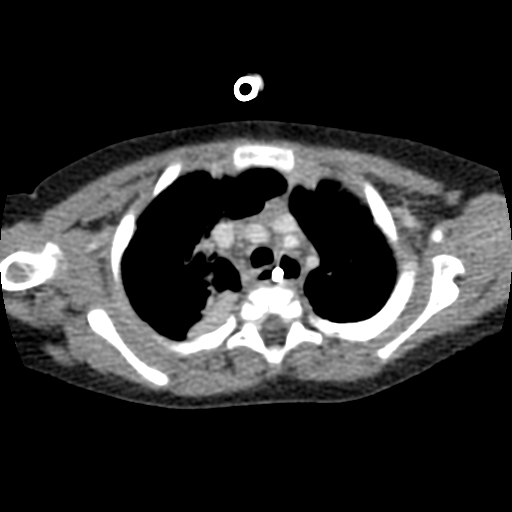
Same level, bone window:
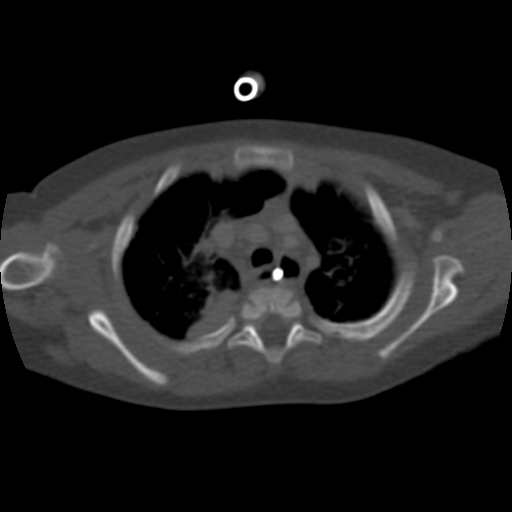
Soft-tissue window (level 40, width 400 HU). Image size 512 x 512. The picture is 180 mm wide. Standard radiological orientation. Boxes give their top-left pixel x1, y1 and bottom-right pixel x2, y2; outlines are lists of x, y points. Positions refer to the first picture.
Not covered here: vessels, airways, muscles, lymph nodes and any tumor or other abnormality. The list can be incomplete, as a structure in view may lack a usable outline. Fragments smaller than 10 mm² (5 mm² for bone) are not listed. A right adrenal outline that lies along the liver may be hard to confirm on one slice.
Axial CT image, boy under 2 years old, with intravenous and oral contrast.
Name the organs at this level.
Right lung, esophagus, spinal canal, thymus and left lung.
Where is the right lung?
Outline [256, 169, 277, 173, 281, 179, 280, 192, 265, 200, 255, 213, 242, 217, 223, 214, 192, 251, 206, 263, 217, 258, 226, 260, 237, 272, 239, 286, 221, 289, 210, 282, 199, 316, 182, 336, 171, 337, 158, 331, 136, 311, 123, 280, 124, 253, 138, 228, 140, 217, 162, 192, 182, 177, 205, 172, 213, 180, 220, 181, 236, 179].
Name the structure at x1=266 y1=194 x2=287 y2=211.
Thymus.
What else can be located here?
Esophagus: outline [283, 252, 292, 253, 296, 255, 300, 260, 302, 264, 302, 274, 300, 278, 293, 282, 283, 283, 258, 282, 254, 278, 255, 273, 262, 268, 273, 264]
Spinal canal: x1=262 y1=315 x2=285 y2=342
Left lung: outline [322, 182, 333, 184, 339, 193, 347, 195, 369, 216, 393, 262, 394, 276, 387, 297, 375, 312, 361, 319, 334, 321, 323, 317, 316, 312, 306, 293, 306, 280, 320, 265, 321, 256, 291, 211, 290, 198, 297, 188, 314, 192]
Bones: outline [48, 243, 55, 245, 59, 250, 59, 253, 54, 255, 56, 264, 52, 275, 40, 283, 23, 289, 11, 290, 4, 288, 2, 284, 1, 262, 11, 254, 19, 251, 33, 254, 41, 253]; outline [95, 309, 101, 309, 105, 312, 122, 342, 141, 362, 165, 375, 167, 381, 164, 384, 154, 383, 144, 377, 112, 343, 92, 329, 88, 321, 88, 314]; x1=111 y1=214 x2=133 y2=277; x1=154 y1=164 x2=180 y2=193; outline [231, 316, 235, 320, 234, 327, 215, 347, 208, 349, 199, 349, 197, 351, 189, 353, 182, 353, 172, 348, 172, 346, 176, 346, 179, 344, 190, 343, 200, 336, 216, 330, 223, 325]; outline [259, 288, 269, 291, 282, 288, 290, 290, 293, 294, 290, 301, 296, 300, 301, 308, 300, 314, 296, 317, 286, 319, 276, 312, 267, 311, 253, 322, 266, 349, 281, 350, 286, 345, 287, 335, 294, 322, 299, 322, 306, 330, 319, 334, 321, 341, 319, 343, 301, 341, 286, 350, 276, 363, 269, 361, 263, 353, 246, 345, 228, 347, 228, 340, 240, 332, 249, 321, 242, 317, 242, 307, 245, 303, 252, 303, 249, 295]; outline [248, 144, 259, 146, 274, 146, 287, 150, 291, 153, 293, 158, 293, 164, 288, 170, 280, 170, 275, 167, 265, 165, 250, 165, 247, 167, 238, 167, 234, 162, 234, 153, 237, 148]; outline [410, 271, 414, 273, 412, 277, 413, 283, 411, 292, 403, 308, 396, 318, 374, 337, 366, 340, 346, 339, 341, 337, 337, 332, 331, 334, 325, 333, 312, 321, 324, 320, 335, 324, 347, 324, 368, 320, 385, 306, 394, 292, 402, 274]; x1=365 y1=185 x2=396 y2=240; outline [439, 255, 452, 256, 458, 259, 463, 267, 463, 272, 458, 272, 452, 277, 452, 281, 458, 289, 456, 298, 450, 304, 433, 313, 387, 357, 382, 358, 378, 355, 378, 351, 404, 332, 426, 308, 432, 290, 432, 278, 434, 274, 434, 264, 432, 260]
Skin surface: outline [236, 120, 299, 122, 396, 136, 440, 148, 493, 169, 499, 178, 505, 203, 510, 206, 511, 229, 511, 270, 498, 331, 401, 383, 366, 397, 335, 403, 290, 402, 171, 409, 83, 389, 28, 367, 16, 344, 6, 306, 1, 299, 0, 239, 9, 196, 29, 192, 57, 170, 110, 144, 175, 128]